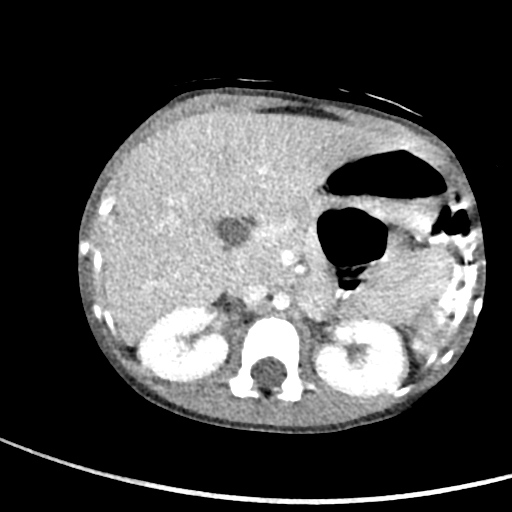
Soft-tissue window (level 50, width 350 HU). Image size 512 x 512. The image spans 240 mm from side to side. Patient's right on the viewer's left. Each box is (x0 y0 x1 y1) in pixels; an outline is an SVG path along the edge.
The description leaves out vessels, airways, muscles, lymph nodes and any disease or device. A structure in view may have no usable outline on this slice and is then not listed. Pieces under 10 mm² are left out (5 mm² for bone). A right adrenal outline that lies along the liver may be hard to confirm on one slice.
Axial CT image, 4-year-old girl, contrast given.
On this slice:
- Spinal canal: outline M265 357H272L279 360L286 370L285 379L276 386L268 387L260 385L256 383L251 377L252 364L255 361Z
- Liver: outline M254 113L334 122L401 145L365 151L334 165L288 214L262 221L234 212L215 217L211 230L226 252L231 267V276L222 292L211 302H185L168 310L146 328L134 345L126 346L117 331L107 300L103 253L110 214L130 167L152 141L187 120L210 115Z
- Gallbladder: outline M225 215H236L245 219L248 222L251 227V234L246 242L236 246H230L222 243L217 238L213 227L214 222L221 216Z
- Spleen: (419 313 438 341)
- Stomach: outline M396 147L407 148L423 156L447 180V194L428 226L421 229L405 227L350 204L330 205L308 216L300 213V204L332 169L356 156Z
- Pancreas: outline M296 229H307L310 231L324 261L325 272L323 274L314 273L301 254L292 248H285L281 252L280 260L293 274L290 284L286 288H279L266 284L252 283L248 278L247 270L249 262L255 253L268 239Z
- Duodenum: outline M284 217H292L295 220L296 225L290 229L269 236L261 243L247 262L246 286L243 293L237 298L229 297L227 295V289L233 276V267L230 255L231 252L234 249L248 243L252 238L255 228L260 224Z
- Small intestine: outline M338 206L365 210L396 227L410 244L435 246L446 252L450 266L446 284L438 300L421 314L415 326L374 318L315 321L296 305L293 293L296 281L302 276H324L328 272L311 220L317 213Z
- Large intestine: (410 336 438 355); outline M454 190L461 193L469 210L476 243V274L467 307L450 337L445 340L441 334L440 321L433 309L446 289L452 267L448 252L443 247L429 242L427 231L434 223L444 201Z
- Right kidney: outline M187 304H206L214 307L217 312L204 329L188 335L185 343L189 345L204 335L219 333L226 338L228 348L223 362L213 373L195 381L182 382L166 379L152 372L138 359L137 349L145 333L156 321Z
- Left kidney: outline M349 320H376L397 332L408 359L407 373L397 387L378 395L355 396L339 391L318 374L315 367L317 348L332 340L334 324Z
- Bones: (81 242 89 253); (94 250 102 271); (94 306 101 316); (99 197 114 218); (104 311 113 329); outline M270 318L284 319L290 323L298 337L297 369L302 389L300 398L294 401L278 397L283 391L281 386L287 377V370L284 363L272 355L258 359L250 367V376L253 381L250 389L257 393L256 397L248 395L240 397L231 390L229 381L238 374L242 366V350L248 331L260 320Z; (393 388 409 396); (428 353 435 362); (436 352 451 364); (473 298 481 315)
- Skin surface: outline M214 85L276 88L380 108L430 129L459 160L473 192L486 245L487 296L479 326L460 364L437 391L414 407L384 421L328 433L232 429L195 421L148 401L117 374L100 351L82 308L76 262L80 217L92 181L114 142L147 113L181 92Z